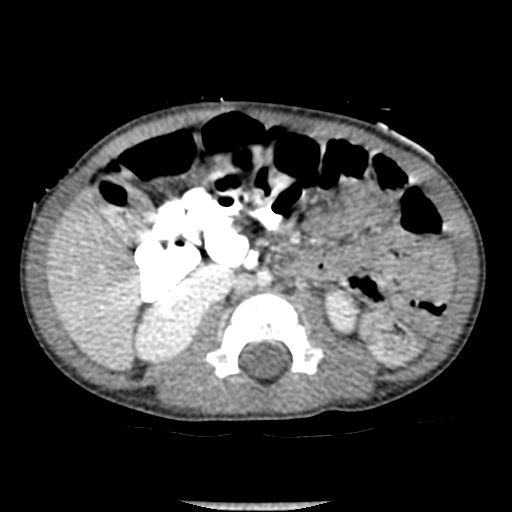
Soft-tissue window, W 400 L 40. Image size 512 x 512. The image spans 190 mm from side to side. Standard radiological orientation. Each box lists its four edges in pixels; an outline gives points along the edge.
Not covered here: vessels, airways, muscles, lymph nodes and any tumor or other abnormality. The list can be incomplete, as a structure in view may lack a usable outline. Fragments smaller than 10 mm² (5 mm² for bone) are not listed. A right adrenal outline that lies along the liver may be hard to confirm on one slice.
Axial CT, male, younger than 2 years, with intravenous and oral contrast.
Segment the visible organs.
Liver at outline (84, 182) (90, 187) (113, 244) (137, 273) (138, 303) (132, 330) (132, 362) (125, 371) (103, 367) (77, 348) (58, 319) (46, 282) (46, 261) (52, 234) (62, 212). Small bowel at outline (328, 136) (357, 140) (389, 154) (420, 181) (443, 212) (453, 239) (457, 270) (449, 307) (433, 338) (428, 339) (388, 309) (364, 306) (345, 289) (299, 285) (264, 266) (238, 269) (207, 261) (154, 300) (142, 303) (133, 247) (173, 191) (206, 173) (217, 158) (247, 146) (257, 147) (282, 176) (292, 181) (310, 178) (318, 171) (322, 140). Large bowel: outline (226, 110) (242, 111) (314, 138) (319, 148) (315, 172) (302, 178) (289, 177) (279, 171) (264, 150) (255, 144) (217, 155) (203, 155) (186, 173) (138, 184) (152, 199) (155, 208) (137, 238) (128, 244) (119, 241) (106, 223) (93, 188) (94, 179) (107, 161) (137, 142) (191, 126); outline (372, 310) (388, 312) (424, 337) (427, 340) (427, 344) (421, 353) (400, 367) (391, 369) (382, 365) (367, 349) (358, 334) (361, 315). Right kidney at outline (207, 265) (221, 265) (228, 269) (232, 276) (228, 291) (203, 314) (189, 344) (181, 353) (163, 361) (141, 359) (134, 344) (138, 326) (146, 310) (189, 275). The left kidney is at left=325, top=290, right=357, bottom=333. Bone: outline (259, 294) (279, 296) (293, 307) (297, 323) (306, 332) (309, 348) (321, 351) (312, 374) (294, 372) (290, 349) (283, 341) (277, 339) (248, 341) (237, 357) (238, 371) (221, 378) (215, 373) (216, 368) (206, 360) (209, 353) (222, 346) (223, 334) (231, 324) (236, 308) (245, 300). The body surface (skin) is at outline (192, 103) (234, 107) (279, 104) (341, 114) (385, 126) (422, 147) (438, 162) (460, 190) (475, 218) (485, 258) (484, 291) (477, 318) (463, 347) (442, 372) (399, 399) (362, 411) (281, 421) (182, 422) (140, 413) (103, 399) (72, 381) (49, 359) (30, 327) (20, 292) (20, 255) (34, 206) (81, 156) (115, 130) (153, 112).